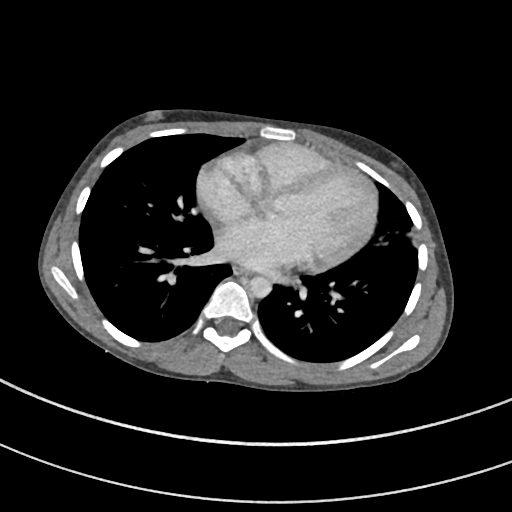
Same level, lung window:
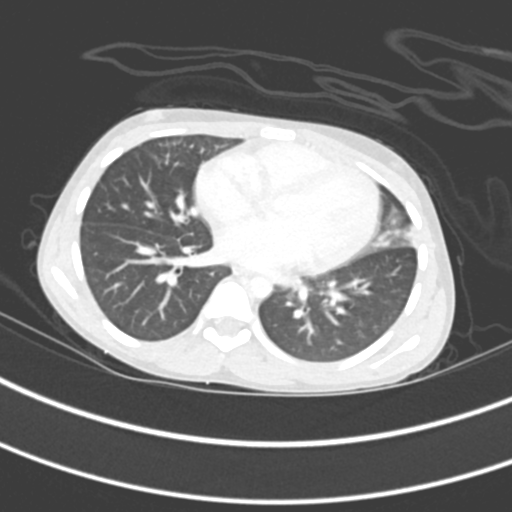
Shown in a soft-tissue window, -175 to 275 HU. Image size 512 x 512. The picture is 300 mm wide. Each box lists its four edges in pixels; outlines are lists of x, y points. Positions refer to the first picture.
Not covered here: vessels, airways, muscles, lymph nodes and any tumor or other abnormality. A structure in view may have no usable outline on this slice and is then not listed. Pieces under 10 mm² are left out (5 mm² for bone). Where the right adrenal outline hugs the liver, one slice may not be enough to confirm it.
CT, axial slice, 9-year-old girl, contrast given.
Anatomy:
| Label | Position |
|---|---|
| Spinal canal | outline (226, 317) (232, 318) (238, 322) (238, 331) (233, 335) (225, 334) (217, 327) (217, 323) |
| Right lung | outline (187, 134) (208, 134) (241, 141) (203, 161) (193, 183) (194, 204) (185, 214) (184, 195) (180, 193) (175, 199) (180, 211) (169, 213) (176, 223) (189, 216) (200, 216) (209, 227) (213, 244) (200, 253) (192, 252) (193, 245) (185, 245) (181, 249) (183, 256) (159, 257) (155, 256) (153, 247) (137, 242) (136, 251) (150, 257) (128, 261) (171, 265) (168, 271) (155, 279) (159, 284) (166, 282) (170, 286) (178, 281) (179, 275) (174, 271) (183, 266) (199, 268) (222, 264) (231, 272) (213, 288) (188, 327) (166, 339) (145, 341) (119, 329) (104, 314) (88, 286) (80, 252) (82, 213) (92, 189) (117, 158) (152, 138) with a hole (168, 290) (168, 300) (160, 313) (159, 305) |
| Left lung | outline (381, 186) (403, 205) (411, 221) (403, 235) (417, 252) (415, 279) (403, 310) (380, 337) (343, 359) (307, 361) (290, 355) (266, 334) (258, 316) (260, 303) (275, 286) (290, 288) (304, 302) (309, 289) (303, 281) (305, 276) (315, 277) (337, 268) (370, 246) (387, 246) (390, 232) (378, 232) with a hole (332, 280) (336, 282) (335, 288) (346, 298) (335, 306) (329, 305) (330, 298) (326, 293) (327, 283) with a hole (300, 307) (304, 315) (295, 318) (293, 312) |
| Heart | outline (266, 141) (300, 144) (337, 164) (363, 173) (371, 180) (377, 194) (375, 221) (369, 237) (356, 251) (321, 271) (291, 269) (268, 274) (232, 259) (222, 250) (216, 240) (214, 226) (197, 195) (201, 169) (213, 158) |
| Esophagus | left=233, top=264, right=251, bottom=274 |
| Nipple region of the right breast | left=143, top=111, right=163, bottom=121 |
| Nipple region of the left breast | left=390, top=160, right=403, bottom=170 |
| Skeleton | left=52, top=267, right=77, bottom=297; left=71, top=242, right=82, bottom=279; left=76, top=188, right=89, bottom=212; left=101, top=148, right=122, bottom=166; outline (104, 320) (109, 322) (122, 333) (135, 340) (139, 345) (135, 347) (128, 346) (118, 341) (104, 327); left=151, top=129, right=184, bottom=136; outline (210, 327) (219, 336) (227, 336) (232, 338) (244, 329) (250, 332) (250, 336) (247, 341) (227, 351) (223, 351) (204, 336) (204, 330); outline (227, 282) (236, 283) (245, 292) (249, 310) (252, 315) (252, 317) (248, 321) (238, 319) (232, 315) (207, 317) (204, 313) (204, 310) (212, 300) (216, 289); outline (256, 321) (260, 332) (269, 343) (289, 358) (291, 361) (285, 360) (272, 353) (260, 341) (253, 329) (253, 325); outline (263, 126) (270, 126) (273, 128) (290, 130) (295, 134) (295, 136) (292, 140) (267, 138) (261, 135) (260, 131); outline (389, 332) (392, 333) (390, 338) (371, 355) (350, 367) (344, 369) (340, 368) (346, 360) (362, 352); outline (359, 162) (373, 170) (388, 184) (385, 185) (364, 171) (357, 164); outline (415, 335) (419, 337) (419, 341) (413, 348) (410, 350) (398, 352) (378, 366) (374, 368) (371, 367) (372, 364) (391, 354); left=405, top=283, right=420, bottom=314; left=406, top=202, right=421, bottom=228; left=418, top=244, right=427, bottom=269 |
| Outer skin contour | outline (172, 109) (210, 110) (329, 126) (370, 139) (399, 157) (419, 179) (429, 197) (451, 271) (451, 323) (434, 357) (420, 369) (391, 383) (346, 391) (293, 393) (158, 375) (119, 359) (78, 332) (53, 305) (40, 280) (38, 257) (50, 216) (74, 173) (106, 134) (139, 114) |